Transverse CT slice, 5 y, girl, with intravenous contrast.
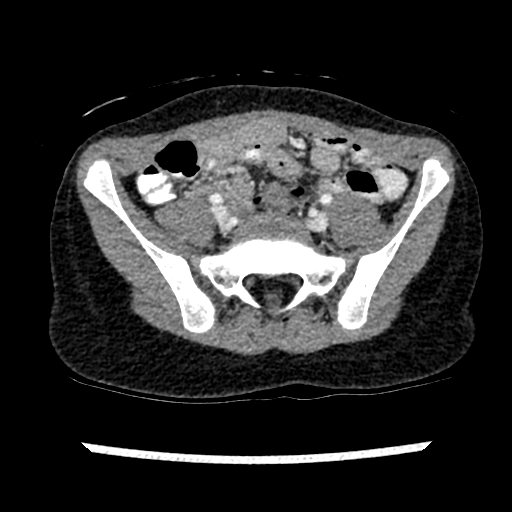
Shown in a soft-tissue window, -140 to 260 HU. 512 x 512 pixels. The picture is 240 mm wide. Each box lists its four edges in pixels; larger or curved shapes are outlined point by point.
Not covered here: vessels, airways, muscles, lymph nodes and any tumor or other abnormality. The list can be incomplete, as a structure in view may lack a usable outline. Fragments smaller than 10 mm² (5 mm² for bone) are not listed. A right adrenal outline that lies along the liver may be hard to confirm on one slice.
Outlined structures:
- Small intestine: outline (262, 116) (273, 116) (285, 122) (285, 150) (304, 166) (305, 171) (299, 179) (283, 180) (264, 166) (249, 167) (254, 183) (250, 200) (255, 213) (237, 218) (216, 190) (185, 196) (155, 207) (141, 199) (134, 179) (161, 145) (174, 138) (210, 136); outline (307, 133) (343, 134) (387, 159) (407, 176) (409, 184) (405, 192) (398, 200) (384, 205) (377, 205) (348, 191) (334, 194) (320, 192) (316, 172) (309, 162) (309, 144) (305, 137)
- Large intestine: left=252, top=181, right=315, bottom=211
- Bones: outline (99, 160) (109, 165) (121, 206) (134, 227) (155, 246) (181, 257) (187, 263) (194, 283) (213, 307) (213, 322) (208, 329) (195, 332) (185, 327) (175, 294) (136, 235) (111, 208) (86, 187) (84, 181) (88, 170); outline (249, 240) (291, 240) (322, 256) (340, 258) (345, 266) (326, 292) (312, 292) (293, 306) (291, 303) (304, 282) (300, 275) (292, 272) (249, 273) (241, 282) (254, 302) (251, 304) (235, 294) (224, 294) (200, 268) (203, 258) (222, 254); outline (429, 159) (434, 159) (440, 164) (448, 180) (421, 209) (405, 232) (375, 286) (364, 322) (354, 329) (348, 329) (338, 319) (339, 302) (354, 277) (360, 259) (386, 245) (407, 220) (418, 196) (424, 163)
- Skin surface: outline (225, 83) (298, 85) (326, 90) (392, 117) (430, 128) (453, 144) (475, 184) (483, 233) (473, 304) (473, 338) (465, 354) (454, 365) (424, 379) (375, 389) (300, 386) (223, 398) (180, 399) (98, 383) (78, 375) (63, 363) (52, 345) (48, 330) (51, 300) (49, 229) (56, 193) (69, 160) (89, 136) (106, 126) (142, 114) (186, 92)